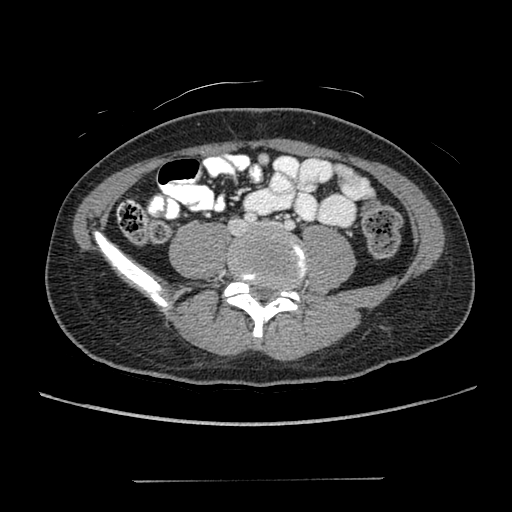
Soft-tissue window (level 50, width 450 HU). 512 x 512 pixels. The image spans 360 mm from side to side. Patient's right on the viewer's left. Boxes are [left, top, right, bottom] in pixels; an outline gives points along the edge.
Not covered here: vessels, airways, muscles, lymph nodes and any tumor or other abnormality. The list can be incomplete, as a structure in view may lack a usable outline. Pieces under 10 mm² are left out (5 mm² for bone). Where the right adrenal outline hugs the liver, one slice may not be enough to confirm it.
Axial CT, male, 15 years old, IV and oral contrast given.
Anatomy:
Large intestine: [116, 198, 173, 247]; [360, 200, 403, 258]
Small intestine: outline 225,152 247,154 252,162 260,152 271,158 289,155 299,161 317,158 341,162 367,176 377,195 356,202 354,223 347,228 323,225 317,220 306,221 291,208 263,217 246,213 241,205 244,196 266,186 274,173 269,162 264,167 264,180 260,184 253,184 245,169 236,173 236,179 224,173 212,178 205,169 202,171 199,181 209,185 216,198 220,193 225,195 226,208 223,212 199,213 183,206 178,218 164,218 148,211 148,199 159,192 156,173 162,164 187,155 202,161
Skeleton: outline 96,232 100,233 108,243 116,248 134,265 144,272 152,274 154,276 154,280 160,288 156,291 156,293 166,302 166,305 160,305 152,298 150,292 128,277 123,276 122,273 119,274 113,265 113,262 102,251 97,242 95,238; outline 234,282 243,282 247,284 249,288 248,293 262,307 265,307 270,302 282,297 283,296 281,293 283,291 289,294 295,292 299,299 294,299 288,295 285,297 297,307 294,310 280,311 267,320 264,319 262,321 262,335 260,337 254,336 253,332 255,324 252,317 242,308 229,303 227,301 229,297 224,295 225,289; [244, 274, 253, 279]; [294, 246, 305, 276]
Outer skin contour: outline 218,108 301,108 330,114 378,134 417,161 453,204 471,252 475,278 473,300 465,321 456,333 417,357 359,377 271,387 229,383 193,385 116,369 83,353 59,326 46,293 46,259 62,203 88,170 123,143 173,118